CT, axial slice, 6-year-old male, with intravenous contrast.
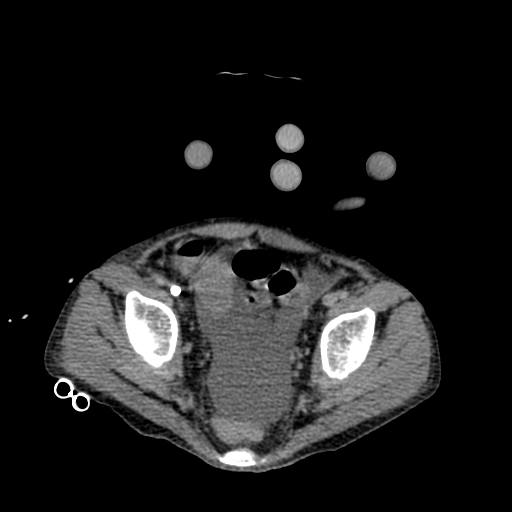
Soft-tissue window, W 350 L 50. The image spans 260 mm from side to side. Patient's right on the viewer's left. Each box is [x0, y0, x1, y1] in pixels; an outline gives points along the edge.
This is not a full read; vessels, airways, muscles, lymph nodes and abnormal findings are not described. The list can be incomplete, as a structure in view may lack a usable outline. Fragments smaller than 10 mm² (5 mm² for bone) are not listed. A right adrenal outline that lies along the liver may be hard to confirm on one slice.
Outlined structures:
| Label | Position |
|---|---|
| Large intestine | outline 191,235 201,236 205,251 219,257 231,274 233,302 228,311 219,319 211,317 192,288 171,265 170,251 172,246 179,239; about 8.3 cm² on this slice |
| Rectum | outline 214,415 222,416 235,422 245,422 261,428 263,430 263,436 261,441 258,443 245,445 234,445 224,442 215,435 210,426 210,419; about 2.9 cm² on this slice |
| Small intestine | outline 246,246 273,248 284,254 303,278 310,299 310,308 299,310 280,303 270,303 262,310 246,309 242,305 237,281 228,260 233,250; about 10.2 cm² on this slice |
| Skeleton | outline 132,291 167,306 177,323 174,351 168,360 157,367 146,361 135,350 128,336 125,323 126,297; outline 234,451 244,451 251,454 256,454 263,459 261,462 257,464 250,465 228,464 220,460 220,458 222,458 226,454; outline 365,308 369,308 374,313 372,338 365,357 345,377 331,377 324,370 321,360 320,342 324,328 329,322 342,314 358,312 |
| Outer skin contour | outline 223,216 258,218 283,224 363,258 406,287 422,305 437,338 440,376 433,393 409,411 348,445 261,472 214,467 170,443 136,431 109,409 71,395 49,372 45,349 54,323 80,279 115,253 158,232 196,220 |